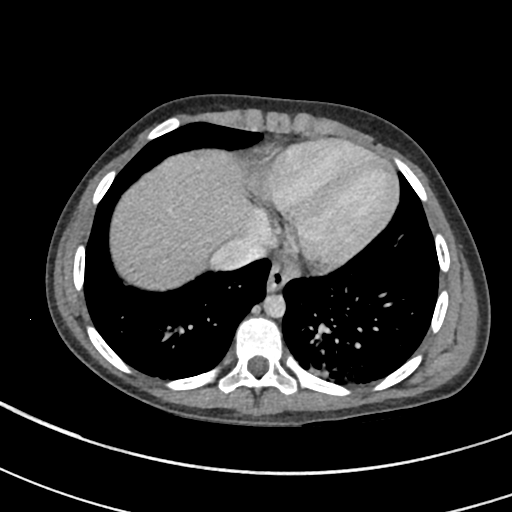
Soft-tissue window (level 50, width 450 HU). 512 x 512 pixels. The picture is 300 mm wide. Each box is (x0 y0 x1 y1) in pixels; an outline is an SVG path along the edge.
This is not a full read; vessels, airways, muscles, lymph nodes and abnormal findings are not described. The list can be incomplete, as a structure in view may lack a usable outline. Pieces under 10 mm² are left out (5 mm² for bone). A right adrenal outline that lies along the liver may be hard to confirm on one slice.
Pediatric CT, axial slice, girl, 10 years old, with contrast.
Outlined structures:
The right lung is at outline M195 122L256 132L260 139L234 149L194 147L178 151L167 155L132 181L117 198L107 226V251L115 275L124 286L163 294L177 290L207 272H233L264 259L270 265L263 298L253 304L237 324L224 355L206 371L171 379L149 375L127 363L96 328L84 292L86 248L98 205L124 167L149 142Z with a hole M178 323L186 332L161 342L163 333L160 330L168 324L174 327Z. Liver at outline M206 148L227 150L245 167L243 219L246 233L216 246L205 268L179 286L154 291L133 285L116 270L109 247L110 222L119 199L131 185L166 158Z. Heart: outline M310 137H338L356 142L390 162L398 181L397 203L381 230L345 262L316 275L295 270L279 254L251 237L245 217L246 179L253 163L280 144Z. The spinal canal is at (247 356 268 375). The esophagus is at (267 264 289 293). Left lung at outline M401 177L421 203L437 257V294L425 334L398 367L376 379L360 381L349 370L338 379L333 376L338 366L330 367L325 360L318 367L310 361L308 367H303L290 350L282 331L286 313L284 288L291 280L322 278L339 270L376 239L388 227L398 209Z with a hole M320 321L330 326L333 322L337 327L332 335L325 334L322 343L315 348L308 343L314 333L307 328L302 332L301 329L308 322L315 327Z. Skeleton at (73 246 84 289); outline M90 327L97 332L104 342L121 360L129 370L128 372L116 367L97 350L88 334V328Z; outline M110 172L114 173L111 183L101 198L96 203H94L93 196L98 184Z; outline M173 118L178 121L176 127L155 137H148L149 134L156 127Z; outline M213 370H215L213 377L209 381L195 388L176 390L168 385L169 383L176 380L190 378Z; outline M252 318H263L275 325L279 333L281 350L278 362L295 381L296 390L294 392L286 394L273 385L257 387L239 385L226 393L219 387L220 381L238 363L239 358L236 353L238 330L244 322Z with a hole M257 354L266 357L269 361V369L260 380H257L246 369L248 359Z; outline M289 357H291L297 365L306 372L326 382H330L338 386H341L349 392L345 395H333L302 386L297 374L287 364Z; outline M417 356L421 357L420 362L415 369L407 376L383 389H375L389 375Z; outline M397 159L406 165L418 179L426 194V198L424 200L418 195L398 167L396 163Z; outline M444 291L446 292L448 297V304L443 321L439 329L435 332L432 328V318L438 298Z; (436 235 450 271). Outer skin contour at outline M201 94H244L351 106L392 123L418 144L453 197L475 243L487 282L490 303L487 347L476 372L460 390L439 401L409 409L293 427L216 423L180 417L143 403L101 378L67 346L55 327L46 297L48 249L67 201L96 160L140 118L172 100Z.